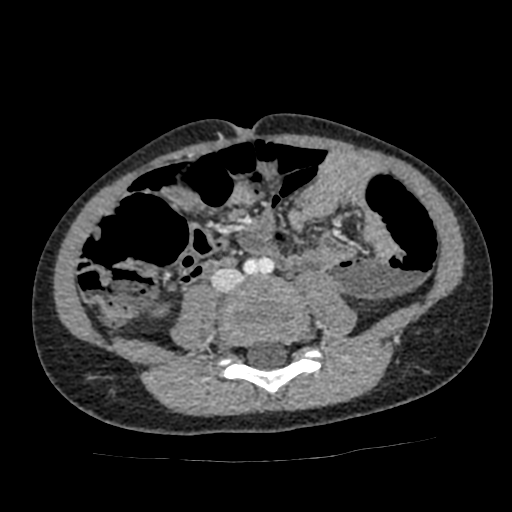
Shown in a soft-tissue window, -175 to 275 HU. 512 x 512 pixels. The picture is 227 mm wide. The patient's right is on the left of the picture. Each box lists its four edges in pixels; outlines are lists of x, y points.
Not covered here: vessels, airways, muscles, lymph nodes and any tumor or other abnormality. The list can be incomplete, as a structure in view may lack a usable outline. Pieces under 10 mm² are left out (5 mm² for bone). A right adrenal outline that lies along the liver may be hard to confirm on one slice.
Pediatric CT, axial slice, 5 y, boy, contrast-enhanced.
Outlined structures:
Large bowel: outline (133, 191) (147, 191) (164, 197) (189, 219) (192, 235) (194, 226) (199, 224) (220, 240) (221, 245) (212, 254) (201, 257) (190, 244) (163, 277) (159, 292) (146, 311) (129, 323) (110, 327) (82, 300) (74, 279) (74, 266) (82, 240) (94, 221) (116, 199); left=184, top=151, right=234, bottom=208; left=274, top=231, right=286, bottom=242. Small bowel at outline (183, 157) (191, 159) (181, 174) (183, 184) (195, 202) (215, 212) (216, 214) (213, 217) (206, 219) (192, 217) (167, 196) (152, 189) (141, 188) (127, 191) (124, 189) (134, 177) (151, 166); outline (188, 252) (190, 252) (199, 260) (212, 260) (221, 256) (230, 255) (238, 259) (238, 264) (232, 267) (222, 267) (216, 269) (198, 281) (188, 285) (181, 285) (177, 280) (177, 268) (182, 257); outline (256, 138) (351, 152) (398, 174) (427, 208) (437, 229) (439, 254) (431, 274) (407, 293) (369, 299) (342, 291) (320, 269) (284, 271) (269, 257) (253, 255) (243, 249) (235, 232) (264, 212) (268, 195) (264, 194) (258, 203) (231, 206) (235, 179) (217, 149) with a hole (275, 228) (288, 234) (283, 244) (273, 239). Right kidney at left=150, top=302, right=169, bottom=316. The bone is at outline (313, 350) (316, 350) (320, 355) (311, 357) (310, 359) (319, 362) (319, 368) (312, 372) (299, 373) (281, 385) (274, 392) (270, 392) (246, 379) (227, 378) (223, 374) (224, 370) (228, 366) (236, 363) (262, 371) (278, 370) (304, 358) (307, 352). The body surface (skin) is at outline (277, 114) (314, 116) (385, 141) (425, 163) (460, 196) (481, 231) (491, 267) (491, 313) (474, 355) (453, 378) (415, 400) (367, 415) (288, 431) (156, 434) (112, 425) (75, 406) (58, 391) (46, 374) (38, 356) (32, 325) (34, 279) (42, 252) (56, 225) (94, 182) (170, 130) (201, 120) (249, 126).